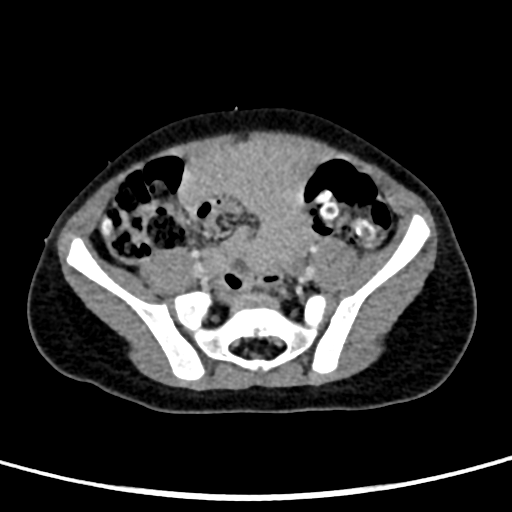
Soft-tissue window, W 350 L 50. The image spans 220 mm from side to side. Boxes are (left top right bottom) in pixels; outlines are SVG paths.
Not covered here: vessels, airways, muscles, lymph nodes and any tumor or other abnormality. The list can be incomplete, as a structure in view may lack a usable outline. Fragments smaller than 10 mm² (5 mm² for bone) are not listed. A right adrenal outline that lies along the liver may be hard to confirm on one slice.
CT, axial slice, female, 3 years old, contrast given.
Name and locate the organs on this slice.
The small intestine is at outline M255 139L290 142L331 154L309 170L300 190L303 215L317 239L308 247L304 269L298 275H291L275 266L254 275L227 269L222 272L219 283L213 285L202 264V249L229 238L242 225L249 226L255 236L260 221L245 209L239 214L221 212L216 217L221 228L218 231L198 225L179 198L188 161L207 148Z; about 26.3 cm² on this slice. The large intestine is at outline M165 154L180 155L186 162L175 211L186 224L191 242L183 249L157 251L143 263H125L111 253L103 239L100 229L102 216L117 185L133 168Z; (222 268 283 290); outline M336 157L351 162L368 174L389 208L391 229L383 243L374 249L360 250L340 235L319 236L308 223L302 202L304 183L318 164Z; about 25.9 cm² on this slice. Gonad (ovary) at (217 291 231 304). Skeleton: outline M76 238L83 242L102 271L121 288L148 304L166 306L175 328L192 347L200 361L204 371L200 377L197 379L178 377L162 346L136 310L123 298L91 279L67 261L72 242Z; outline M194 292H203L210 300L198 328L204 331L220 329L242 310L259 308L274 310L292 324L310 330L312 326L305 315L308 301L314 296H321L325 305L315 328L316 334L305 349L267 369L260 365L252 369L231 360L210 356L196 340L197 331L180 320L175 300L179 296Z with a hole M263 335L282 338L288 344V349L269 362L244 360L227 350L228 344L236 338Z; outline M415 215L424 220L429 229L428 236L407 263L364 298L342 345L335 368L326 373L316 371L313 368L316 349L338 306L345 298L352 296L362 288L385 266L402 242Z. The outer skin contour is at outline M256 106L306 110L348 128L417 176L443 206L473 279L477 312L473 333L461 359L447 379L430 393L403 403L363 411L178 415L143 407L73 379L54 368L39 351L29 327L30 285L49 232L73 198L104 167L157 128L202 112Z.